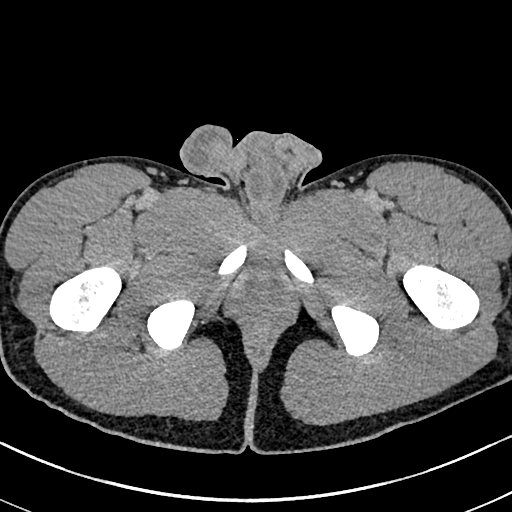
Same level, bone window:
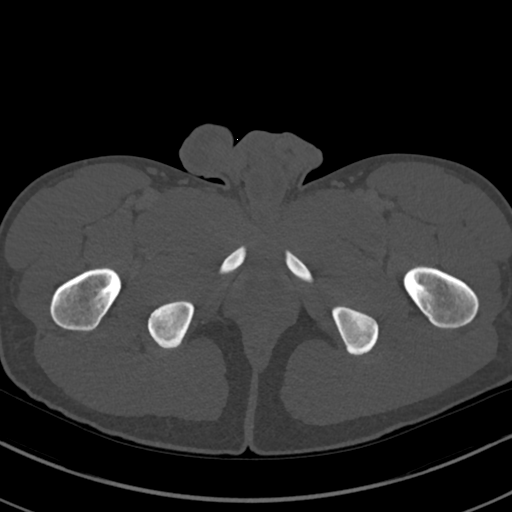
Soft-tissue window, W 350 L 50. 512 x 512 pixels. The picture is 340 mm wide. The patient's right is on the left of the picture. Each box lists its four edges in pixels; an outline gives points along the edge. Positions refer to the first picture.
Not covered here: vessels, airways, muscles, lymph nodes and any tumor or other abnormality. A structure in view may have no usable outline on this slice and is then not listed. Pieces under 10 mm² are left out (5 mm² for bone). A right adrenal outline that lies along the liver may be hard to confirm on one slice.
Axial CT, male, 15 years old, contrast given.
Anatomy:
[{"structure": "upper right femur", "location": ["outline (93, 269) (110, 269) (117, 273) (120, 285) (116, 297) (93, 329) (82, 331) (58, 326) (50, 314) (50, 304) (55, 290) (64, 282)"]},
{"structure": "upper left femur", "location": ["outline (419, 266) (445, 272) (462, 281) (473, 291) (478, 301) (478, 307) (470, 322) (458, 328) (442, 328) (429, 320) (412, 300) (404, 285) (405, 273)"]},
{"structure": "remaining bones", "location": ["outline (177, 300) (190, 301) (193, 304) (194, 312) (181, 343) (176, 348) (164, 349) (160, 347) (149, 334) (147, 321) (150, 314) (156, 308) (165, 303)", "outline (241, 245) (245, 246) (246, 248) (246, 255) (243, 262) (232, 272) (227, 274) (221, 274) (219, 272) (219, 269) (224, 259)", "outline (287, 249) (301, 260) (309, 270) (313, 280) (310, 283) (296, 277) (289, 270) (285, 262) (285, 251)", "outline (337, 305) (345, 305) (363, 312) (371, 316) (376, 321) (378, 325) (378, 338) (374, 346) (367, 353) (355, 356) (348, 353) (346, 350) (331, 313) (332, 308)"]},
{"structure": "body surface (skin)", "location": ["outline (207, 125) (221, 127) (237, 137) (252, 132) (297, 136) (316, 149) (319, 154) (317, 170) (321, 174) (375, 156) (417, 154) (460, 164) (487, 180) (511, 207) (510, 382) (363, 443) (284, 455) (189, 453) (143, 445) (71, 419) (22, 390) (0, 363) (1, 217) (30, 184) (67, 164) (104, 156) (133, 156) (175, 164) (187, 138)"]}]